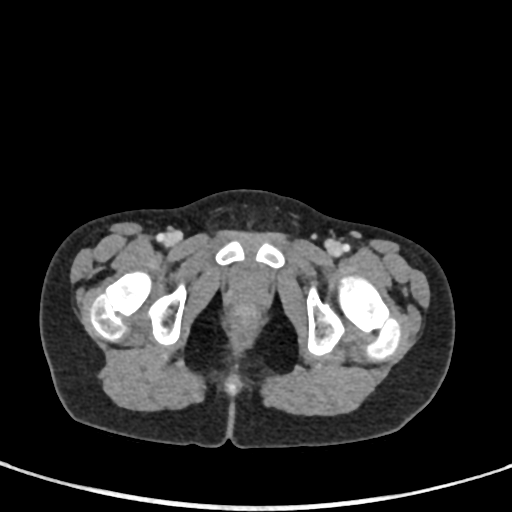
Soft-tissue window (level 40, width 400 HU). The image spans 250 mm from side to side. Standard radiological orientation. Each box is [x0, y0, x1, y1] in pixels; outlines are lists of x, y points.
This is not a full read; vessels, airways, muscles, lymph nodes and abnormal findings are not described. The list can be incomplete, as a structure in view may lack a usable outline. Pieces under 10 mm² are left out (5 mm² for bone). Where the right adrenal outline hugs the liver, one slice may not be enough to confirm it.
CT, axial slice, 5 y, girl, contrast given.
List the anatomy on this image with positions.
Right proximal femur at outline 133,272 141,272 148,277 150,283 149,291 144,301 136,310 128,315 119,313 117,315 124,327 123,334 114,339 108,338 99,332 92,321 92,305 111,285 126,274. Rectum: [228, 302, 261, 335]. Left proximal femur: outline 349,274 366,279 397,322 399,342 396,349 386,358 373,358 367,349 378,339 382,330 379,327 369,332 362,330 345,315 340,307 338,284 344,276. Other bones at [149, 287, 185, 344]; [216, 242, 243, 264]; [256, 244, 283, 267]; [308, 290, 343, 355]. Skin surface at outline 238,189 280,194 330,216 394,232 424,248 437,261 447,279 453,301 453,350 438,390 405,425 381,437 339,445 250,449 238,447 228,439 221,446 206,448 193,443 174,444 83,426 66,411 46,362 39,324 42,285 58,247 77,228 102,216 130,210 171,208 218,192.